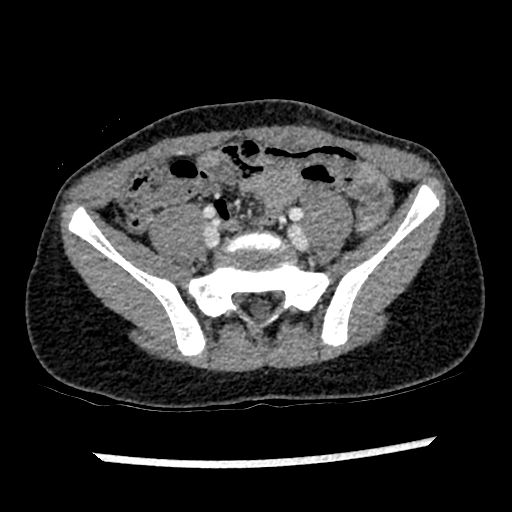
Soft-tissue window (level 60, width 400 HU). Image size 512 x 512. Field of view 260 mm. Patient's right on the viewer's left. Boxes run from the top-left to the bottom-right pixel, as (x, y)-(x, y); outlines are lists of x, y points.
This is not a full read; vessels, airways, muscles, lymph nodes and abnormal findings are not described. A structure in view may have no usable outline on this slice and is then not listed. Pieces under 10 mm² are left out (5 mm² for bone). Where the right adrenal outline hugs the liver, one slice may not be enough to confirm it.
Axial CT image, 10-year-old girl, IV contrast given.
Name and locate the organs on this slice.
Large bowel at outline (155, 159) (165, 160) (166, 170) (152, 203) (151, 223) (144, 232) (135, 233) (126, 228) (124, 212) (115, 200) (115, 197) (126, 179) (136, 168); outline (364, 204) (375, 204) (382, 206) (387, 212) (387, 218) (380, 226) (371, 231) (358, 232) (354, 226) (354, 215) (357, 208). Small bowel: outline (241, 139) (252, 139) (291, 152) (319, 144) (344, 148) (385, 176) (392, 192) (392, 206) (388, 209) (379, 202) (359, 201) (346, 185) (337, 189) (313, 187) (286, 207) (274, 224) (253, 225) (251, 219) (263, 214) (262, 198) (258, 194) (245, 193) (236, 183) (229, 183) (219, 192) (206, 196) (197, 193) (185, 202) (169, 205) (155, 214) (153, 212) (156, 197) (173, 160) (193, 160) (204, 150) (214, 150); outline (218, 198) (225, 198) (227, 200) (230, 213) (241, 225) (239, 231) (223, 232) (218, 228) (221, 223) (221, 220) (211, 202) (212, 200). Bone: outline (80, 207) (85, 210) (110, 245) (126, 261) (139, 270) (151, 276) (165, 279) (174, 285) (202, 333) (205, 342) (199, 353) (184, 355) (178, 348) (169, 316) (152, 291) (118, 263) (69, 229) (68, 225) (73, 213); outline (286, 262) (304, 272) (322, 273) (329, 281) (308, 310) (293, 305) (284, 307) (283, 290) (244, 291) (234, 292) (231, 295) (235, 309) (228, 309) (212, 316) (202, 311) (189, 292) (188, 286) (191, 280) (207, 276) (218, 268) (232, 267) (236, 270) (259, 272) (279, 268); outline (255, 233) (269, 234) (277, 238) (280, 241) (280, 243) (277, 247) (272, 249) (256, 248) (253, 246) (240, 247) (233, 251) (230, 251) (228, 249) (228, 246) (231, 242) (237, 238); outline (423, 185) (426, 185) (434, 193) (439, 204) (403, 237) (368, 274) (352, 302) (347, 322) (346, 340) (335, 346) (325, 343) (321, 336) (324, 317) (342, 278) (349, 271) (374, 256) (392, 238) (404, 221). The body surface (skin) is at outline (260, 99) (286, 99) (319, 106) (419, 144) (438, 159) (463, 202) (483, 271) (483, 321) (469, 354) (439, 377) (380, 396) (268, 400) (187, 410) (128, 405) (79, 391) (56, 380) (41, 365) (30, 344) (25, 298) (40, 236) (61, 186) (97, 154) (164, 116) (197, 106).